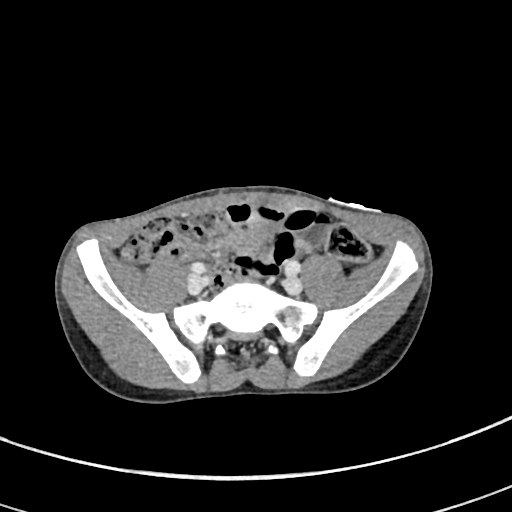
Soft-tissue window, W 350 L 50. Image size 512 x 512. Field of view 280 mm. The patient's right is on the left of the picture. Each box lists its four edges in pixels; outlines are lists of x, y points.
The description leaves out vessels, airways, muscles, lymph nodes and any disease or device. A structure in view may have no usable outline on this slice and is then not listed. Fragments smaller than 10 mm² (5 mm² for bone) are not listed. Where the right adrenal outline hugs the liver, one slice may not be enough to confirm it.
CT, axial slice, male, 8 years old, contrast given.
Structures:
Small intestine: outline (239, 202) (257, 204) (273, 211) (314, 209) (327, 212) (332, 220) (321, 250) (286, 261) (276, 277) (235, 280) (216, 293) (209, 290) (207, 265) (201, 260) (163, 257) (143, 267) (133, 264) (134, 251) (128, 241) (136, 230) (151, 220) (208, 212)
Large intestine: left=119, top=247, right=132, bottom=259; outline (337, 221) (348, 223) (372, 247) (374, 256) (370, 261) (364, 263) (347, 261) (333, 257) (326, 252) (325, 242) (329, 228) (334, 222)
Bones: outline (87, 240) (97, 242) (101, 259) (111, 280) (133, 306) (147, 313) (164, 315) (178, 341) (192, 353) (197, 362) (199, 375) (194, 381) (187, 383) (180, 379) (158, 349) (136, 325) (97, 292) (85, 273) (77, 251) (78, 246); outline (246, 283) (258, 284) (286, 298) (311, 304) (317, 310) (316, 315) (310, 323) (303, 326) (299, 336) (293, 341) (286, 340) (279, 328) (270, 322) (256, 331) (234, 331) (215, 321) (208, 326) (204, 337) (199, 342) (194, 342) (176, 323) (176, 308) (195, 302) (208, 302) (228, 287); left=217, top=348, right=221, bottom=352; outline (399, 242) (404, 243) (412, 251) (417, 263) (416, 269) (342, 331) (313, 374) (301, 375) (298, 373) (294, 367) (298, 352) (316, 332) (324, 314) (329, 310) (351, 306) (362, 299) (380, 280)
Skin surface: outline (232, 186) (291, 188) (353, 208) (390, 212) (406, 218) (419, 229) (431, 256) (431, 290) (409, 348) (388, 373) (364, 387) (341, 393) (235, 394) (176, 403) (139, 403) (123, 399) (103, 389) (86, 374) (62, 328) (54, 293) (58, 261) (70, 237) (91, 222) (134, 214) (194, 192)